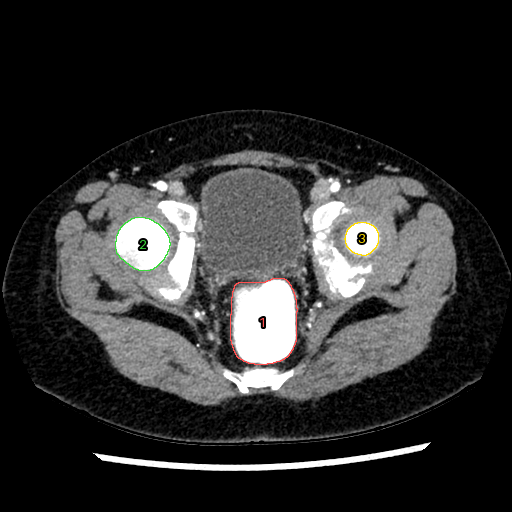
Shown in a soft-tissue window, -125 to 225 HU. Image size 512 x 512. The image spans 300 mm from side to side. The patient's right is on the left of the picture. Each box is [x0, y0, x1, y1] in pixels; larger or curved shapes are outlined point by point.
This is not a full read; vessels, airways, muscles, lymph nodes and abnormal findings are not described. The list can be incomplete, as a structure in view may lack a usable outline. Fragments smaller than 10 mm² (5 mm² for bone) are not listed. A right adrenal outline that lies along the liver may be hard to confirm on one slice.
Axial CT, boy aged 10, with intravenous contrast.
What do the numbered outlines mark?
1: rectum
2: right femoral head
3: left femoral head
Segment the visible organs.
Right femoral head at [115, 217, 170, 270]. The urinary bladder is at outline 240,168 270,170 284,177 298,191 304,249 293,265 257,273 225,272 203,265 199,189 210,177. Rectum at outline 272,278 286,279 293,289 297,308 296,341 289,355 280,361 267,364 248,363 236,356 230,340 232,291 238,282 264,282. Left femoral head: [344, 222, 378, 255]. Other bones at outline 166,200 189,205 196,212 193,231 187,231 185,233 188,237 192,238 195,243 187,285 179,297 173,299 164,297 159,291 160,288 179,288 179,285 172,278 168,270 168,265 177,251 180,232 177,226 170,221 158,207 160,202; outline 271,370 275,370 277,374 283,374 290,371 293,371 293,373 275,390 272,389 269,385 261,387 249,386 247,392 245,393 240,391 237,385 224,375 225,371 230,372 232,375 242,376 246,372 257,374; outline 333,201 343,203 348,210 332,220 329,226 329,235 321,241 334,247 351,267 361,266 365,268 369,265 371,266 372,275 369,281 363,284 357,292 347,297 337,297 333,294 330,284 326,279 329,269 319,262 313,245 317,233 313,229 313,214 319,207. Outer skin contour at outline 236,109 298,114 377,140 430,169 474,205 489,225 510,265 510,298 489,358 472,384 430,411 368,433 309,443 247,445 187,445 128,433 71,409 36,384 22,358 1,298 1,274 29,213 59,185 113,147 172,122.